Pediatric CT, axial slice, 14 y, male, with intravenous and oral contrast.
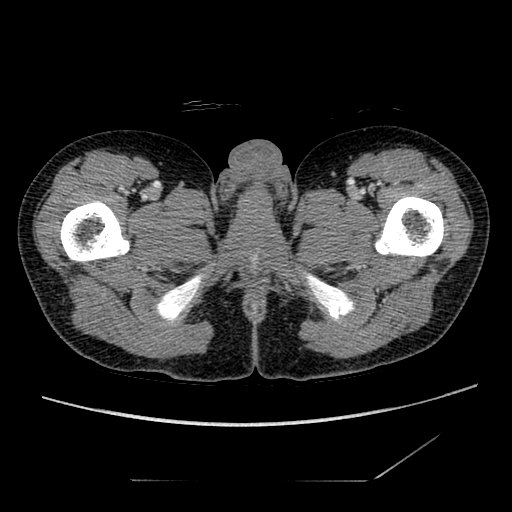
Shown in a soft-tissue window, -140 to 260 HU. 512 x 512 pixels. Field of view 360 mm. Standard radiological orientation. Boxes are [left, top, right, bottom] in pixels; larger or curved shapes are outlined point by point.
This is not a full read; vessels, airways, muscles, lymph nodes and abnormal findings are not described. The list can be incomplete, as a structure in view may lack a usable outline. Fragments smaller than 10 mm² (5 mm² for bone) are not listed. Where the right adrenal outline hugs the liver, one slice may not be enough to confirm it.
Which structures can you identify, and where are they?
| Organ or tissue | Where |
|---|---|
| Right proximal femur | outline 94,202 103,203 112,212 123,239 128,243 128,249 118,255 78,261 73,259 64,248 61,240 62,223 66,215 74,208 |
| Left proximal femur | outline 406,197 423,198 438,206 443,219 441,241 433,252 423,256 400,252 380,253 376,250 376,243 383,233 390,211 396,202 |
| Other bones | outline 196,277 199,277 199,281 195,288 195,291 178,314 173,319 169,319 161,315 158,310 158,304 163,299 163,297 170,291 179,289 179,287; outline 308,276 311,276 320,282 341,291 352,303 352,309 345,314 339,314 337,318 331,316 328,308 316,296 314,291 316,288 310,284 |
| Skin surface | outline 378,125 415,130 450,149 472,171 487,201 489,235 479,274 450,327 434,345 421,353 361,373 328,379 290,381 250,375 212,383 180,381 156,373 116,371 89,361 58,336 42,312 20,257 18,215 35,176 68,144 113,130 153,132 179,140 218,171 226,164 232,151 249,140 270,142 288,165 296,166 328,138 |